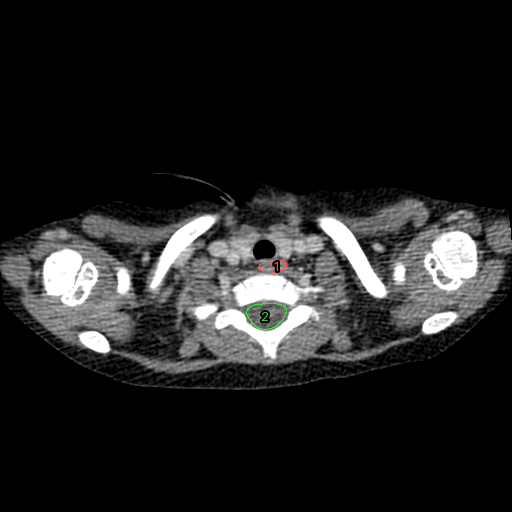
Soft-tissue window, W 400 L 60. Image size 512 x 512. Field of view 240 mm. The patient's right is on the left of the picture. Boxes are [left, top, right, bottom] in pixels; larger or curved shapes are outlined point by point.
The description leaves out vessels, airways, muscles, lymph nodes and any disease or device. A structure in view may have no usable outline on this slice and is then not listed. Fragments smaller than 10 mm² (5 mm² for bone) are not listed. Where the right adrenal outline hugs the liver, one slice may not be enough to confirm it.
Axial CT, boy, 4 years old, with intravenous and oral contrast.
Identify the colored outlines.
1: esophagus
2: vertebral canal
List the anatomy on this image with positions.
The vertebral canal is at [246, 303, 286, 329]. Esophagus at [258, 260, 286, 272]. Bone: [43, 249, 97, 306]; [79, 331, 109, 352]; [117, 268, 129, 293]; outline 203,216 210,216 214,218 214,220 208,228 197,236 180,253 170,264 160,282 154,288 152,288 150,285 158,267 160,257 170,238 180,228; [195, 305, 216, 319]; outline 299,305 308,306 313,309 317,313 317,318 311,314 305,321 292,328 277,344 274,357 267,355 263,346 256,339 245,331 238,329 231,323 221,328 215,326 218,314 229,309 235,309 241,312 245,316 246,322 254,328 262,331 269,331 281,325 288,318 289,313; outline 259,275 281,276 287,282 290,282 294,286 301,289 319,289 316,291 300,291 298,293 298,298 293,304 275,299 259,299 240,305 236,298 234,288 243,283 245,280; outline 323,218 332,218 343,224 350,231 373,272 383,285 386,292 383,296 375,296 367,290 346,255 321,226 320,221; [394, 264, 404, 282]; [422, 312, 456, 333]; [424, 231, 477, 290]. The body surface (skin) is at outline 266,182 304,190 396,187 435,198 497,208 510,215 510,294 459,340 427,359 348,377 254,390 174,389 117,381 59,352 20,321 1,298 0,248 3,239 105,202 175,206 203,198 241,194.